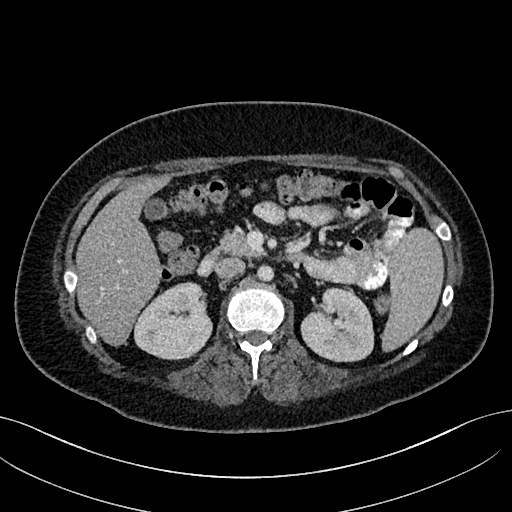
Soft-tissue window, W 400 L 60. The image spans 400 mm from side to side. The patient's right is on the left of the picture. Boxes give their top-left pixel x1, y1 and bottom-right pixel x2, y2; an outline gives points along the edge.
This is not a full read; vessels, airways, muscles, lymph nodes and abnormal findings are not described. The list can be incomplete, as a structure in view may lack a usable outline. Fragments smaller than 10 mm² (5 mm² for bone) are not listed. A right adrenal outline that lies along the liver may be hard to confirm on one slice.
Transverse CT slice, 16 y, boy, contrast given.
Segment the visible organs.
| Organ or tissue | Where |
|---|---|
| Liver | outline [160, 176, 169, 177, 167, 183, 143, 201, 138, 216, 159, 261, 157, 286, 139, 311, 126, 339, 113, 346, 102, 338, 79, 307, 76, 252, 88, 226, 116, 195, 133, 184] |
| Right kidney | outline [183, 282, 191, 282, 201, 288, 200, 297, 206, 304, 205, 311, 212, 323, 208, 339, 196, 353, 182, 359, 163, 358, 143, 350, 134, 339, 134, 327, 139, 316, 159, 294] |
| Gallbladder | x1=144 y1=197 x2=167 y2=220 |
| Large intestine | x1=155 y1=230 x2=199 y2=281; x1=166 y1=179 x2=229 y2=217; x1=235 y1=179 x2=271 y2=197; x1=275 y1=168 x2=344 y2=205; x1=373 y1=294 x2=389 y2=315 |
| Duodenum | outline [241, 244, 256, 251, 259, 255, 238, 256, 231, 254, 223, 254, 219, 257, 214, 268, 210, 273, 205, 276, 198, 275, 197, 269, 200, 263, 204, 257, 215, 247, 221, 245, 228, 249, 231, 249] |
| Pancreas | x1=221 y1=232 x2=243 y2=247 |
| Spinal canal | x1=248 y1=330 x2=264 y2=344 |
| Small intestine | outline [365, 174, 386, 177, 396, 185, 399, 193, 410, 196, 415, 205, 412, 223, 390, 254, 387, 277, 382, 286, 374, 290, 315, 278, 299, 261, 292, 261, 285, 255, 303, 252, 320, 260, 332, 260, 344, 253, 345, 244, 354, 236, 363, 238, 367, 243, 378, 239, 386, 231, 388, 220, 377, 209, 360, 219, 337, 216, 317, 227, 300, 219, 288, 219, 273, 225, 252, 210, 263, 200, 285, 210, 295, 205, 319, 203, 333, 205, 340, 210, 344, 204, 338, 199, 339, 192, 347, 182, 359, 181] |
| Left kidney | outline [329, 288, 340, 288, 351, 292, 364, 304, 369, 313, 373, 327, 373, 346, 371, 351, 361, 359, 353, 361, 328, 359, 314, 351, 300, 333, 302, 321, 311, 312, 319, 312, 333, 321, 338, 318, 336, 308, 330, 303, 323, 302, 324, 292] |
| Spleen | outline [417, 227, 429, 230, 441, 249, 444, 266, 441, 287, 435, 305, 422, 326, 396, 348, 384, 351, 382, 337, 391, 310, 390, 260, 402, 238] |
| Bones | x1=64 y1=272 x2=76 y2=291; x1=87 y1=327 x2=95 y2=341; x1=228 y1=289 x2=283 y2=332; outline [267, 340, 271, 343, 271, 348, 269, 350, 263, 349, 260, 352, 257, 362, 256, 377, 254, 378, 252, 358, 248, 352, 240, 347, 240, 344, 244, 341, 247, 341, 253, 346, 259, 346]; x1=404 y1=340 x2=417 y2=354; x1=436 y1=223 x2=449 y2=239; x1=442 y1=286 x2=453 y2=305 |
| Skin surface | outline [210, 102, 314, 102, 340, 106, 389, 122, 426, 146, 447, 167, 467, 195, 489, 250, 493, 309, 487, 337, 475, 358, 438, 387, 372, 415, 308, 429, 267, 433, 204, 433, 146, 425, 47, 377, 23, 349, 14, 316, 14, 294, 22, 253, 46, 195, 77, 158, 123, 126, 167, 110] |